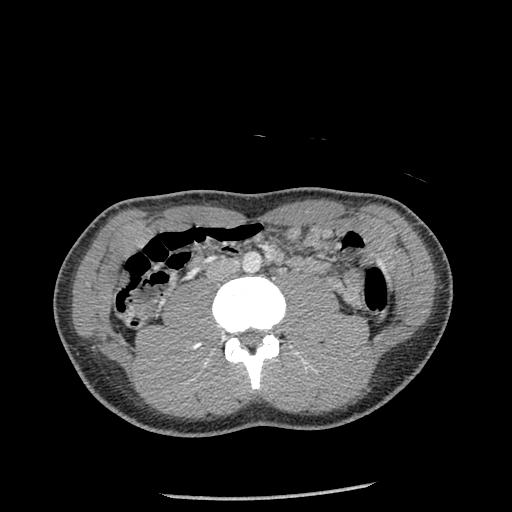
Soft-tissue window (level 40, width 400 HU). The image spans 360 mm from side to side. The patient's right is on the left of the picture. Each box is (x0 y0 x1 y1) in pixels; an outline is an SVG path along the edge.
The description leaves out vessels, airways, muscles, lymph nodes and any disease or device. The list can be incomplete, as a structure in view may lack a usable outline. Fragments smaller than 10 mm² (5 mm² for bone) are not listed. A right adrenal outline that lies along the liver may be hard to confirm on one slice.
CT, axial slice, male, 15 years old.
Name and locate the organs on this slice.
Small intestine: outline M242 222L282 226L340 225L342 230L331 246L336 257L351 260L368 249L374 255V259L363 263L359 271L361 307L358 309L346 302L324 276L293 271L271 246L264 243H256L236 255L206 253L193 269L183 275H177L169 267L154 261L141 249L150 237L170 228Z
Large intestine: outline M136 250H139L153 263L169 269L174 273L176 279L158 314L144 325L133 329L122 323L115 314L113 297L122 264L126 257Z; (333 228 366 258); (361 264 390 317)
Bones: outline M243 277L265 278L283 296L285 301L284 314L270 328L248 327L242 331L232 332L219 325L214 317L212 305L220 288L231 280Z; outline M266 336H272L277 340L279 350L275 356L266 359L263 362L260 372L259 387L254 388L251 384L244 364L241 362L229 361L226 358V343L231 338H235L239 342L241 348L250 355H253Z
Skin surface: outline M301 187L364 192L392 198L415 213L438 240L451 271V309L443 333L421 370L379 408L348 423L324 429L260 425L206 437H178L138 427L104 406L78 375L54 319V288L58 273L69 250L87 226L108 207L130 198L186 190L256 194Z